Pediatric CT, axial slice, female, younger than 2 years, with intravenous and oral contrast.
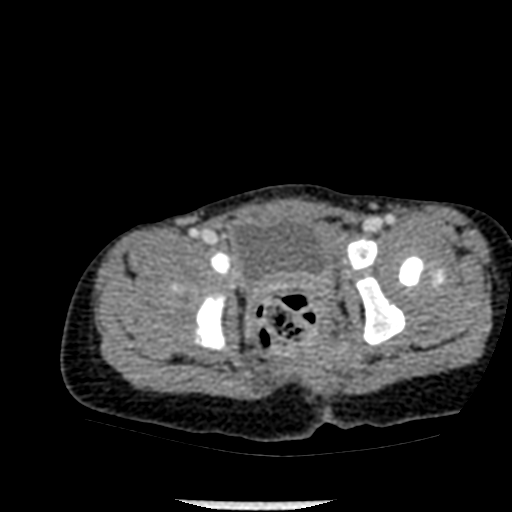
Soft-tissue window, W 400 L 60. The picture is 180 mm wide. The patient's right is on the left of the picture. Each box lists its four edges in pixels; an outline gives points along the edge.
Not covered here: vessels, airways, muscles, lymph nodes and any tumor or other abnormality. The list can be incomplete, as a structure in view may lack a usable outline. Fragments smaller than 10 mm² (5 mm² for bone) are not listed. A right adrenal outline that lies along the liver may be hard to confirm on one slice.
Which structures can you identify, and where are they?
Urinary bladder: outline (286, 221) (306, 224) (319, 234) (328, 257) (325, 271) (319, 275) (246, 275) (236, 255) (234, 229) (244, 223); 5.7 cm²
Large intestine: outline (280, 283) (306, 284) (323, 293) (329, 307) (331, 323) (326, 339) (319, 345) (300, 353) (276, 354) (262, 349) (250, 336) (246, 310) (251, 299) (261, 289); 6.3 cm²
Left femoral head: left=400, top=257, right=421, bottom=284
Other bones: left=197, top=297, right=223, bottom=348; left=212, top=253, right=229, bottom=272; left=348, top=239, right=377, bottom=269; outline (366, 277) (372, 277) (377, 282) (380, 291) (388, 304) (394, 305) (401, 311) (405, 322) (403, 328) (399, 332) (375, 344) (369, 343) (363, 336) (366, 324) (366, 309) (356, 285) (359, 280)
Skin surface: outline (279, 184) (310, 184) (353, 193) (458, 203) (475, 208) (510, 228) (511, 271) (507, 300) (510, 309) (485, 366) (464, 401) (451, 412) (430, 419) (383, 427) (327, 429) (279, 443) (176, 431) (112, 417) (78, 401) (62, 374) (61, 338) (70, 300) (93, 258) (117, 236) (141, 224) (244, 191)